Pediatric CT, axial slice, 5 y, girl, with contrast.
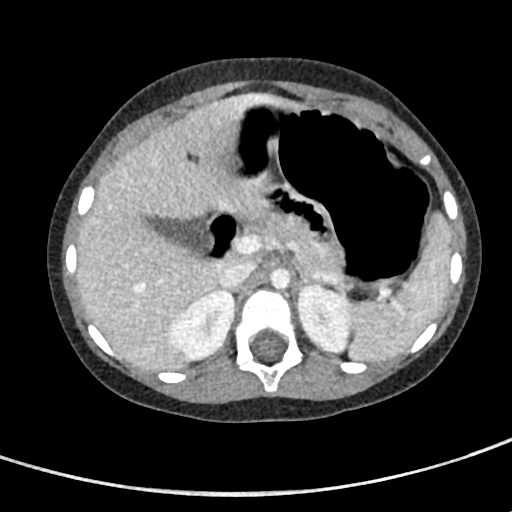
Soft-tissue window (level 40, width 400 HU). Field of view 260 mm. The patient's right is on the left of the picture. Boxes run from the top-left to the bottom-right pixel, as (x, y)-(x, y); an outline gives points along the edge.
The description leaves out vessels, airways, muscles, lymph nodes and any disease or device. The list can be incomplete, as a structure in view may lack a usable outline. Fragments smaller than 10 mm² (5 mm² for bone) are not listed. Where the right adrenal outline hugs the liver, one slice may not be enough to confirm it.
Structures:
Spinal canal: (251, 331)-(285, 362)
Liver: outline (251, 92) (274, 94) (303, 104) (286, 108) (267, 102) (252, 103) (233, 124) (229, 141) (230, 162) (238, 176) (259, 189) (260, 211) (254, 216) (245, 216) (219, 207) (190, 216) (157, 213) (139, 216) (156, 236) (187, 254) (214, 262) (233, 255) (248, 257) (225, 268) (218, 285) (191, 299) (169, 318) (167, 340) (186, 363) (184, 368) (153, 371) (138, 367) (113, 349) (92, 322) (76, 279) (80, 231) (94, 203) (98, 183) (116, 160) (154, 132) (203, 106)
Gallbladder: (142, 216)-(210, 253)
Spleen: outline (436, 210) (444, 216) (451, 234) (450, 292) (445, 307) (395, 357) (380, 362) (351, 358) (348, 349) (353, 329) (352, 303) (385, 303) (405, 286) (428, 244) (426, 229)
Stomach: outline (258, 104) (283, 110) (317, 105) (345, 114) (380, 134) (398, 162) (423, 175) (431, 187) (432, 203) (417, 260) (401, 279) (374, 287) (356, 285) (344, 272) (329, 218) (318, 205) (279, 183) (256, 183) (239, 174) (231, 156) (233, 131) (244, 112)
Pancreas: outline (265, 214) (278, 214) (293, 218) (302, 225) (307, 236) (314, 244) (335, 247) (340, 256) (340, 272) (314, 272) (309, 274) (304, 272) (298, 260) (299, 246) (294, 239) (281, 240) (252, 229) (250, 225) (251, 221)
Duodenum: (204, 211)-(239, 260)
Small intestine: outline (269, 186) (279, 186) (321, 210) (325, 215) (333, 242) (322, 244) (316, 242) (310, 235) (304, 223) (297, 217) (278, 211) (267, 211) (265, 208) (263, 191)
Right kidney: outline (217, 289) (229, 292) (234, 299) (234, 313) (229, 330) (216, 351) (203, 359) (189, 360) (173, 346) (168, 334) (170, 322) (188, 305)
Left kidney: outline (308, 284) (331, 289) (342, 294) (348, 301) (350, 332) (347, 345) (340, 354) (318, 348) (310, 340) (302, 326) (298, 314) (298, 292) (301, 287)
Skeleton: (66, 248)-(75, 269); (78, 188)-(93, 212); (90, 328)-(109, 351); (161, 372)-(182, 382); outline (260, 291) (278, 294) (286, 302) (293, 339) (300, 353) (299, 361) (280, 376) (273, 390) (268, 390) (257, 375) (243, 369) (238, 363) (236, 332) (242, 321) (246, 303) (251, 296) with a hole (264, 327) (280, 331) (287, 336) (290, 342) (282, 360) (270, 367) (255, 362) (248, 347) (250, 336); (343, 362)-(363, 373); (413, 326)-(434, 349); (444, 194)-(457, 216); (450, 255)-(461, 280)
Outer skin contour: outline (235, 57) (307, 58) (343, 66) (373, 79) (393, 93) (422, 122) (447, 153) (467, 186) (481, 239) (481, 269) (473, 305) (455, 343) (438, 366) (420, 382) (393, 397) (345, 413) (306, 421) (225, 423) (199, 420) (145, 407) (113, 392) (87, 369) (64, 332) (50, 290) (47, 241) (52, 213) (69, 174) (113, 114) (142, 88) (184, 67)